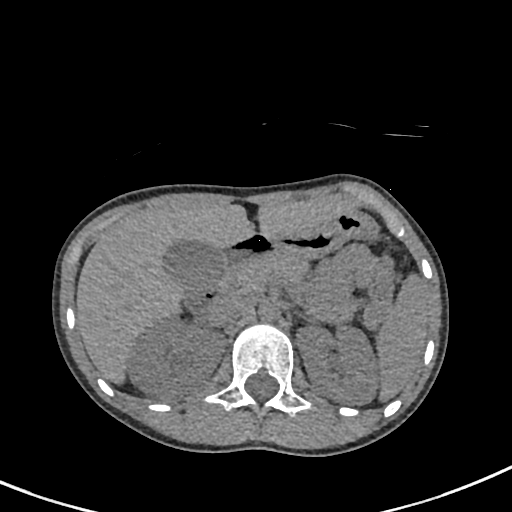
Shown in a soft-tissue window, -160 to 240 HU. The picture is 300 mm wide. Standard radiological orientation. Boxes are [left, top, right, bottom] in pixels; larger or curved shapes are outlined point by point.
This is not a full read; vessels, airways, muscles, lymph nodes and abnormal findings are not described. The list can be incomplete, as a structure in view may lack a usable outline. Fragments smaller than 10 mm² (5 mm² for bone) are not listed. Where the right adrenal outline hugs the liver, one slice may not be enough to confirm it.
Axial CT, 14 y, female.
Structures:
- Spinal canal: [245, 374, 278, 400]
- Liver: outline 224,205 242,206 254,231 222,247 209,239 193,236 175,236 161,246 157,264 163,276 183,290 180,300 182,312 148,324 129,349 123,383 116,385 111,382 88,355 76,307 79,277 94,244 112,224 145,208 181,211; outline 333,193 348,194 358,199 364,205 342,211 312,225 286,229 277,233 268,233 260,227 258,215 261,207 308,200
- Gallbladder: outline 176,238 204,240 220,249 224,259 224,266 216,282 203,289 191,290 173,283 166,277 160,266 160,255 164,246 170,240
- Spleen: outline 410,273 421,277 427,295 428,326 425,343 417,366 408,381 393,398 381,402 378,400 381,372 376,334 388,317
- Stomach: outline 352,210 361,210 377,222 380,231 373,240 349,239 323,257 302,259 284,253 274,237 282,232 316,226
- Pancreas: [232, 256, 309, 298]
- Duodenum: outline 257,233 269,236 281,253 260,257 245,264 236,271 231,277 226,292 216,304 208,320 202,324 198,323 183,305 185,294 188,292 204,291 217,284 226,268 224,249
- Small intestine: outline 354,242 367,245 378,258 377,267 367,288 357,288 353,292 364,299 363,305 349,321 338,325 322,323 305,310 302,301 311,269 319,261 330,258 344,246
- Large intestine: [362, 253, 395, 331]
- Right kidney: outline 176,316 193,326 222,333 226,338 226,346 211,376 199,390 175,399 153,398 130,381 128,357 135,341 149,325
- Left kidney: outline 347,325 363,330 377,360 376,394 364,405 346,405 318,394 295,339 296,330 301,327 322,327 335,336 339,327
- Skeleton: [67, 309, 74, 327]; [98, 379, 112, 395]; [150, 404, 169, 411]; outline 258,325 270,326 288,339 292,349 290,383 295,388 294,393 308,402 309,407 287,412 267,406 266,403 279,391 280,384 273,375 260,374 257,371 251,373 243,385 254,403 227,409 221,403 206,400 208,396 218,395 230,385 234,376 232,361 234,343 242,332; [340, 407, 357, 416]; [384, 401, 400, 416]; [422, 260, 431, 277]; [424, 341, 433, 363]
- Outer skin contour: outline 330,174 361,176 386,190 423,230 443,268 449,305 445,354 426,396 399,426 363,447 328,456 309,457 258,449 202,453 170,447 142,435 114,418 89,396 60,351 52,318 56,260 67,237 83,218 112,198 152,186 264,186